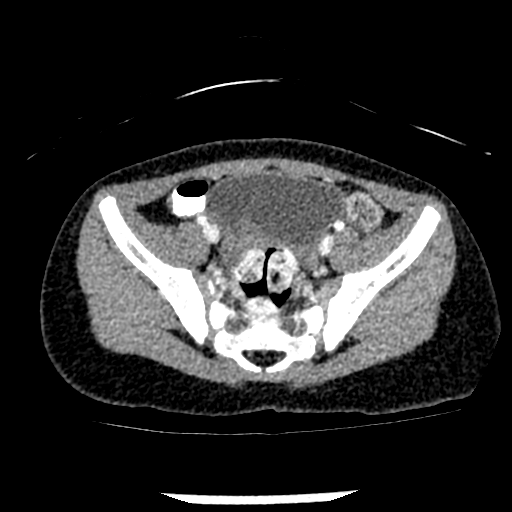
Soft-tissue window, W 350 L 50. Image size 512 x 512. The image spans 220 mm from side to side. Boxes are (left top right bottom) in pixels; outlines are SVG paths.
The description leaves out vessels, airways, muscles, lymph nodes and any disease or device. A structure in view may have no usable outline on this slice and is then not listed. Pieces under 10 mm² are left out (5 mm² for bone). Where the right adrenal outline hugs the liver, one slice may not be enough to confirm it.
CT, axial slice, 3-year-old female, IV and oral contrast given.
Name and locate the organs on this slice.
- Large intestine: (169 177 209 218); (347 189 384 232)
- Urinary bladder: outline M255 171L294 174L339 188L345 198L343 219H335L319 241L306 247L287 245L252 222L228 230L221 229L208 214V197L213 186L230 176Z
- Gonads (ovaries): (219 234 241 265); (297 246 318 270)
- Rectum: outline M269 242L287 246L295 253L301 271V282L296 298L285 310L272 316H260L246 310L235 299L228 279L232 267L246 251Z
- Bones: outline M107 197L114 199L126 225L150 253L189 274L207 310L215 302L229 310L223 329L233 335L243 332L257 319L274 320L289 336L303 335L307 324L302 314L315 306L325 312L329 301L340 292L348 276L378 267L408 236L426 207L433 208L439 220L415 259L374 295L334 347L327 348L322 334L318 332L314 336L315 344L310 356L297 359L277 371L270 368L286 356L284 351L245 349L241 353L257 368L253 371L216 349L217 331L213 327L208 328L201 341L186 329L159 288L124 255L111 236L99 208Z
- Skin surface: outline M236 138H296L345 148L428 182L453 203L481 250L499 307V327L493 348L479 378L466 394L440 405L388 415L267 411L203 417L103 403L83 395L60 376L43 344L39 301L50 251L75 202L96 181L123 167L187 146Z